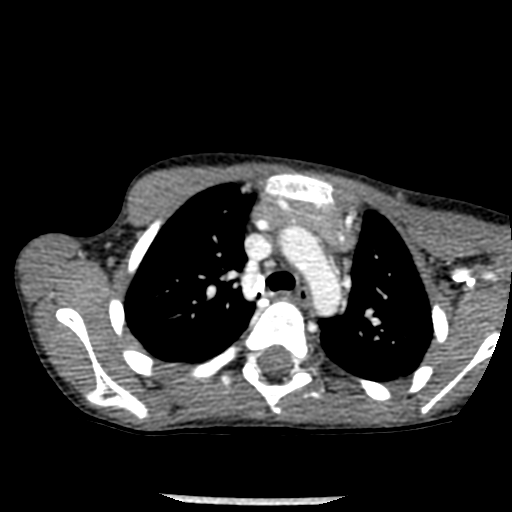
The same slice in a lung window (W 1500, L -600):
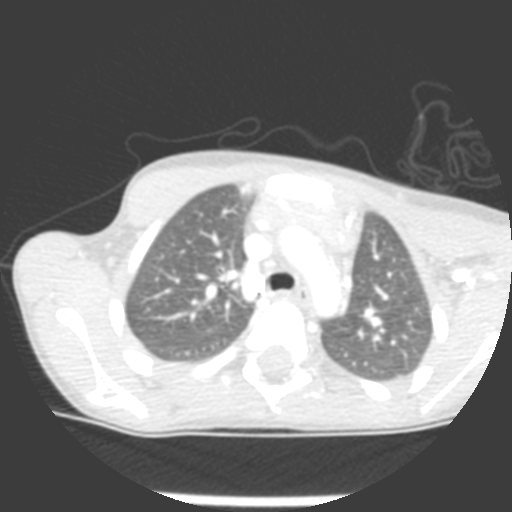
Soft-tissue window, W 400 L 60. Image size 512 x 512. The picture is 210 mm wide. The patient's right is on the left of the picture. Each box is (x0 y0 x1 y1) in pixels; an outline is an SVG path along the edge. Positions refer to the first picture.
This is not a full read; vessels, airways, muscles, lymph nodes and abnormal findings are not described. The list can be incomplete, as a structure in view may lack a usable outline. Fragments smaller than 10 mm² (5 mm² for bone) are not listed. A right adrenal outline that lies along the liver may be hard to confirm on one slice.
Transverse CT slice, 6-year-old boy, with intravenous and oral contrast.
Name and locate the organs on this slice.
Right lung: outline M226 183L237 185L249 198L243 238L246 260L242 269L233 276L244 298L253 306L252 315L242 333L211 357L192 362L160 359L142 345L128 326L126 293L148 249L169 218L194 195Z
Thymus: outline M266 200L300 202L319 208L342 221L354 233L357 241L351 249L341 253L323 235L304 223L290 222L261 229L252 221V209L257 203Z
Spinal canal: (259 346 291 376)
Esophagus: (291 286 309 305)
Left lung: outline M370 213L383 218L405 247L423 290L431 322L429 341L417 364L406 373L385 379H371L354 373L335 361L322 343V323L343 316L348 308L354 258L366 216Z with a hole M370 305L382 320L384 331L378 340L373 339L376 331L362 316L363 310Z
Bones: outline M61 308H70L78 313L85 326L96 361L112 381L127 391L144 406L146 409V415L144 417H139L125 407L117 405H100L88 399L87 396L93 392L97 386L92 360L79 336L56 317V312Z; (109 300 123 334); (123 350 152 375); outline M157 221L159 222V224L153 238L136 267L132 271H130L128 269V265L133 249L144 233L151 225Z; (193 348 234 377); outline M251 355L254 357L253 360L256 367L259 370L258 380L267 386H282L289 383L298 372V369L308 374L311 380L301 387L296 388L281 396L274 404V406L279 408L280 410L277 413L273 410L266 398L244 376L243 369Z; outline M282 301L294 306L302 318L303 334L307 350L299 361L281 344H272L255 350L250 349L246 344V340L252 332L255 323L264 311L269 306Z; (266 174 332 204); (361 380 389 400); (410 366 432 392); outline M493 333H497L498 335L496 337V341L492 347L490 355L466 371L450 389L438 399L426 412L423 413L421 409L463 371L473 359L484 340Z; (432 305 447 342)
Skin surface: outline M200 152L259 153L320 162L407 188L478 204L508 218L511 279L507 302L510 306L485 368L461 406L434 423L395 432L215 428L163 435L123 431L76 407L49 376L32 345L16 290L17 260L23 249L40 236L89 234L102 229L114 218L132 181L143 170L167 158Z